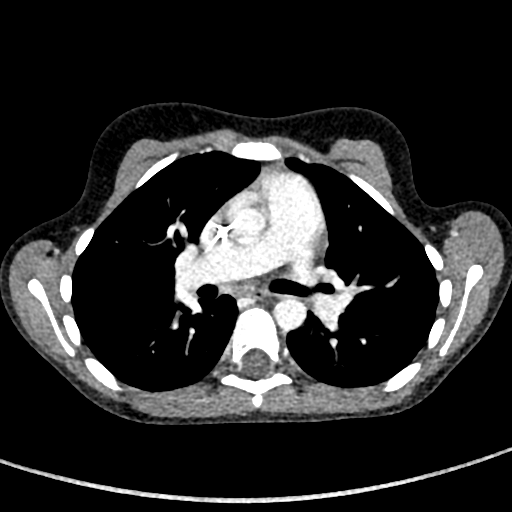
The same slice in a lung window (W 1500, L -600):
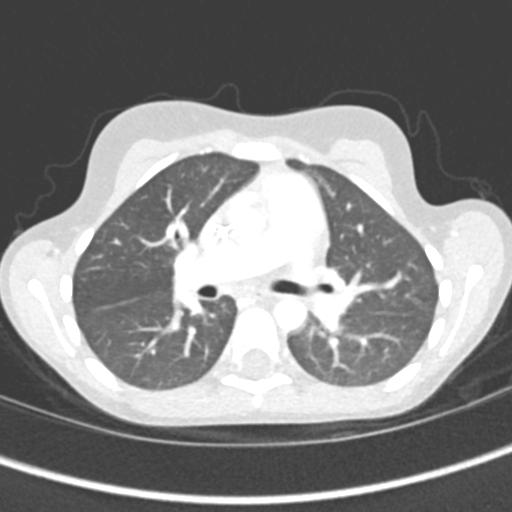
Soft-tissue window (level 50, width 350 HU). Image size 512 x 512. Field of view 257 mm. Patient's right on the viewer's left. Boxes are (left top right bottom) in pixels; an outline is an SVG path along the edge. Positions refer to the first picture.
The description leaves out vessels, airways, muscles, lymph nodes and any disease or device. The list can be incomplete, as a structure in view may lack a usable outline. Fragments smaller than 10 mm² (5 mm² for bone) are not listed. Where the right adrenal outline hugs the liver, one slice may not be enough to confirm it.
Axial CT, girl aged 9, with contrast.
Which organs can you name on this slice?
Right lung, esophagus, vertebral canal and left lung.
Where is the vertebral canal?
Outline M253 347L259 348L270 358L271 368L269 372L263 377H251L245 374L241 369V360L243 355Z.
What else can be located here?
- Right lung: outline M211 152L253 162L255 174L206 219L194 239L190 237L183 219L187 206L167 225L161 239L148 241L139 238L150 248L167 243L176 251L171 264V319L164 327L140 329L162 334L176 332L184 315L183 309H187L191 316L203 317L205 322L206 310L201 302L217 300L221 296H228L235 303L237 311L233 326L219 356L198 379L169 389L139 387L112 372L88 344L78 326L72 302L74 271L96 231L129 196L171 164Z with a hole M189 325L195 327L196 333L190 344V354L185 358L183 345Z with a hole M155 337L158 339L154 345L156 352H145L143 350Z
- Esophagus: (239 287 264 300)
- Left lung: outline M292 160L308 166H324L344 176L418 242L433 269L437 302L427 336L400 369L380 381L366 385H339L323 381L309 373L288 346V337L300 333L310 323L306 335L310 339L314 334L326 338L333 352L331 366L347 370L348 367L340 362L338 350L339 337L344 329L340 319L354 302L362 300L361 294L371 290H389L402 278L399 271L382 283H361L362 272L358 270L347 282L335 267L327 265L330 230L318 184L305 171L290 166Z with a hole M378 331L398 340L369 338L368 345L362 350L358 342L344 336L346 333L367 335Z
- Bone: outline M32 279H36L41 284L57 326L65 341L73 349V355H70L65 350L54 331L49 316L42 303L28 289V283Z; (60 275 71 301); (63 315 79 344); (75 228 93 254); outline M89 358L94 359L100 363L112 375L119 389H112L108 387L94 376L88 369L85 362Z; outline M172 154L176 155L171 162L154 173L142 184L138 186L136 185L142 176L154 164Z; outline M277 373L287 376L291 381L289 383H283L274 386L263 392L261 394L262 401L258 406L254 405L252 402V398L255 395L254 393L232 385L225 384L221 380L222 378L231 374L244 380L257 381L261 379L270 378Z; outline M247 142L269 143L275 147L279 152L280 156L274 159H254L237 156L232 152L237 144Z; outline M253 308H259L271 317L278 342V359L276 361L258 347H253L247 350L241 356L239 363L232 359V343L237 322L242 313Z; outline M352 175L360 178L376 190L390 205L393 212H389L360 187L351 178Z; outline M415 363H418L420 365L419 369L412 378L397 389L390 391H387L385 389L388 382L395 375L409 365Z; (425 245 442 269); (429 318 444 347); outline M473 265L481 266V277L469 291L467 295L466 305L459 325L446 352L443 355H440V350L448 338L458 318L465 291L467 272Z; (440 280 452 306)
- Body surface (skin): outline M160 102H188L253 116H281L329 107H357L382 115L402 135L416 187L427 201L439 205L479 201L510 217V294L484 335L446 378L423 400L398 413L314 422L159 425L132 421L104 410L79 392L35 351L1 308V254L28 230L59 215L75 202L84 186L96 142L112 121L133 108Z